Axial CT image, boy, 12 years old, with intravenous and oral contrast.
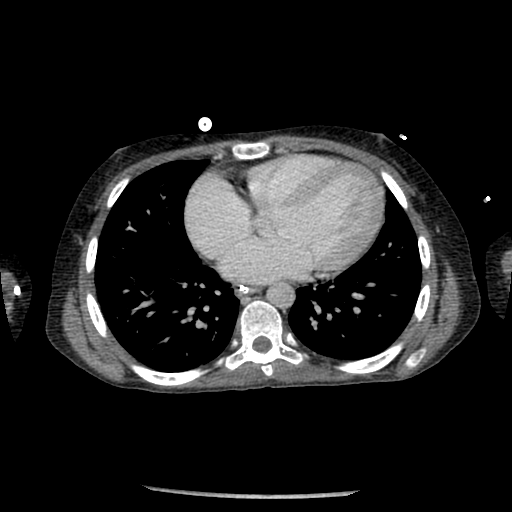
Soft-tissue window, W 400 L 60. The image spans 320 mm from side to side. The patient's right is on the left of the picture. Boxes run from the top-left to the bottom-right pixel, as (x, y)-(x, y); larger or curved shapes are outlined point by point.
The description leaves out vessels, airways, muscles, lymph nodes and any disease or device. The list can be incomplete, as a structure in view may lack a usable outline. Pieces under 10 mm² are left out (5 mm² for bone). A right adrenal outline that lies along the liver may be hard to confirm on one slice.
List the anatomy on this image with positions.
| Label | Position |
|---|---|
| Spinal canal | outline (260, 335) (265, 336) (270, 340) (271, 346) (269, 350) (266, 352) (256, 351) (252, 347) (254, 339) |
| Right lung | outline (180, 160) (207, 162) (183, 200) (183, 228) (201, 263) (229, 286) (239, 302) (231, 336) (216, 356) (181, 371) (162, 371) (136, 358) (112, 332) (98, 298) (96, 256) (104, 224) (125, 188) (145, 172) with a hole (147, 296) (156, 302) (132, 313) (132, 309) with a hole (191, 305) (197, 308) (194, 316) (208, 324) (205, 330) (196, 328) (192, 322) (180, 323) |
| Left lung | outline (389, 194) (407, 217) (417, 241) (421, 279) (411, 315) (401, 332) (377, 353) (356, 359) (319, 353) (298, 338) (288, 321) (296, 292) (305, 287) (315, 290) (321, 284) (325, 284) (328, 291) (335, 287) (335, 280) (362, 258) (376, 241) (386, 222) with a hole (368, 281) (374, 281) (376, 285) (366, 288) (364, 285) with a hole (352, 291) (359, 291) (366, 297) (354, 300) (349, 295) with a hole (311, 299) (322, 308) (317, 330) (311, 327) (308, 319) (315, 315) with a hole (353, 305) (362, 310) (358, 316) (351, 311) |
| Heart | outline (294, 153) (355, 160) (379, 178) (385, 201) (373, 241) (348, 267) (318, 283) (255, 284) (224, 279) (200, 258) (187, 235) (185, 206) (192, 184) (200, 175) (218, 166) |
| Esophagus | (235, 284)-(258, 296) |
| Bones | outline (93, 238) (95, 238) (96, 240) (95, 259) (92, 268) (88, 271) (86, 268) (86, 256) (88, 246); outline (88, 294) (92, 296) (97, 304) (104, 321) (104, 335) (102, 335) (96, 329) (90, 317) (90, 313) (87, 307); (108, 179)-(127, 206); outline (134, 366) (163, 373) (181, 373) (189, 371) (198, 371) (200, 373) (197, 377) (192, 380) (181, 384) (162, 385) (148, 381) (143, 378) (135, 371) (133, 368); (218, 359)-(223, 363); outline (257, 301) (270, 305) (279, 315) (281, 342) (301, 355) (301, 360) (298, 363) (295, 364) (282, 358) (276, 358) (266, 363) (256, 363) (250, 360) (244, 361) (233, 369) (226, 366) (226, 359) (242, 346) (242, 314) (249, 304) with a hole (260, 335) (267, 337) (272, 343) (270, 349) (265, 353) (257, 352) (251, 345); (232, 341)-(237, 345); outline (257, 143) (263, 143) (267, 146) (267, 152) (259, 157) (240, 158) (235, 154) (233, 149) (235, 146) (239, 144); (262, 365)-(272, 375); (287, 334)-(295, 345); outline (398, 345) (400, 346) (399, 351) (385, 365) (374, 371) (365, 373) (353, 373) (345, 371) (340, 368) (346, 364) (376, 356); outline (383, 172) (390, 176) (402, 191) (405, 197) (406, 207) (404, 207) (399, 202) (385, 182) (382, 176); (407, 350)-(422, 365); outline (426, 285) (429, 287) (428, 304) (424, 314) (420, 319) (418, 319) (415, 314) (415, 308) (420, 292); outline (420, 237) (423, 237) (425, 239) (429, 249) (429, 264) (427, 267) (422, 263) (420, 256) (420, 249) (418, 246) |
| Skin surface | (1, 253)-(32, 326); outline (305, 125) (366, 130) (401, 145) (444, 195) (478, 260) (495, 240) (510, 236) (510, 297) (504, 306) (485, 308) (470, 331) (444, 357) (424, 371) (398, 381) (375, 383) (159, 393) (117, 387) (102, 381) (77, 366) (53, 345) (46, 333) (46, 308) (60, 237) (80, 191) (111, 155) (125, 146) (157, 136) (184, 133) (223, 135) |